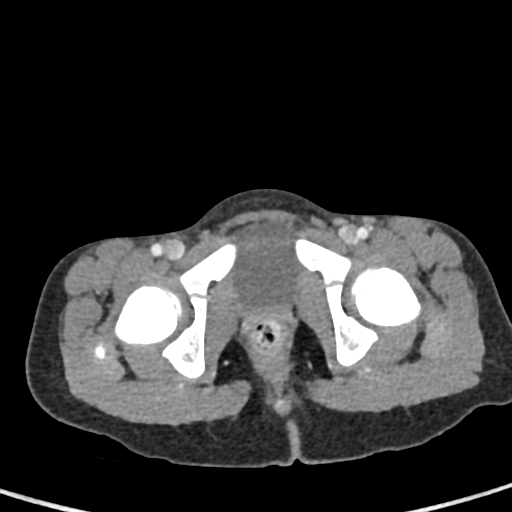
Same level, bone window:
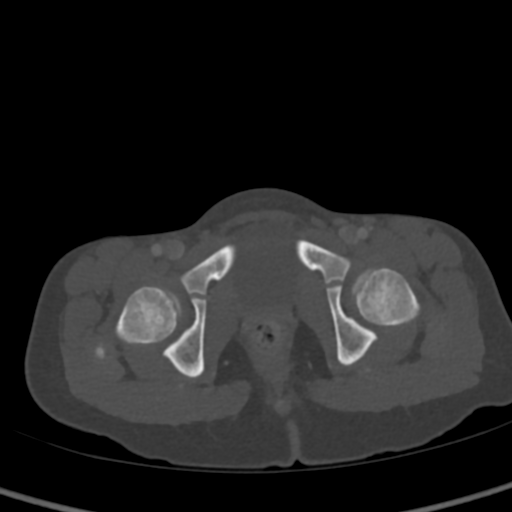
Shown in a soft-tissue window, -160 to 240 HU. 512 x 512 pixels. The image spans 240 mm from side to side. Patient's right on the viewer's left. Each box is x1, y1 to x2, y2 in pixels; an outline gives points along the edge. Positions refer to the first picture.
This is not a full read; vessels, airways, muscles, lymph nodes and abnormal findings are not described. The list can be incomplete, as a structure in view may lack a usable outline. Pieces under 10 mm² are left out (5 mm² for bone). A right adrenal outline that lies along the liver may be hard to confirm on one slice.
Pediatric CT, axial slice, 6 y, female, contrast given.
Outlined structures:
Upper right femur: x1=94 y1=344 x2=105 y2=359; outline [147, 285, 159, 286, 172, 291, 180, 301, 181, 316, 177, 319, 173, 331, 159, 342, 150, 344, 124, 342, 115, 334, 115, 327, 122, 308, 131, 293]
Bladder: outline [258, 221, 281, 222, 290, 226, 295, 233, 292, 298, 286, 306, 243, 309, 237, 302, 238, 232, 243, 226]
Rectum: x1=248 y1=317 x2=289 y2=370
Upper left femur: outline [373, 266, 392, 268, 405, 278, 420, 305, 419, 312, 415, 317, 403, 323, 389, 326, 379, 325, 363, 318, 356, 305, 356, 296, 350, 290, 356, 277, 366, 268]
Remaining bones: outline [192, 296, 204, 298, 206, 300, 206, 317, 203, 338, 204, 370, 195, 378, 189, 378, 180, 373, 162, 354, 165, 348, 175, 341, 193, 323, 195, 312, 191, 301]; outline [227, 244, 232, 245, 235, 249, 233, 263, 227, 273, 219, 280, 210, 280, 207, 284, 204, 295, 198, 293, 188, 293, 180, 278, 187, 271]; outline [300, 239, 307, 240, 346, 258, 350, 262, 350, 267, 343, 280, 333, 280, 327, 284, 324, 281, 324, 276, 319, 270, 312, 271, 308, 269, 300, 261, 296, 252, 296, 242]; outline [337, 284, 340, 284, 342, 287, 340, 305, 343, 312, 362, 326, 372, 330, 377, 336, 377, 339, 371, 344, 363, 356, 347, 366, 341, 364, 337, 359, 334, 324, 326, 292, 327, 287]
Body surface (skin): outline [256, 189, 291, 192, 338, 212, 428, 218, 464, 235, 482, 257, 503, 303, 510, 311, 510, 404, 479, 409, 438, 437, 408, 449, 341, 463, 288, 465, 248, 472, 187, 467, 144, 457, 110, 439, 67, 425, 48, 414, 30, 391, 25, 360, 42, 289, 58, 262, 76, 248, 96, 240, 177, 230, 222, 200]